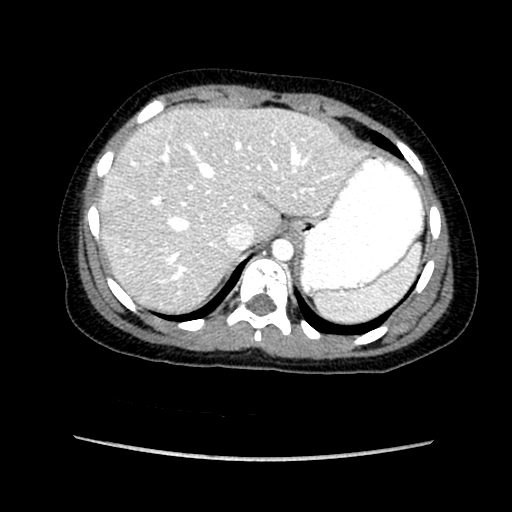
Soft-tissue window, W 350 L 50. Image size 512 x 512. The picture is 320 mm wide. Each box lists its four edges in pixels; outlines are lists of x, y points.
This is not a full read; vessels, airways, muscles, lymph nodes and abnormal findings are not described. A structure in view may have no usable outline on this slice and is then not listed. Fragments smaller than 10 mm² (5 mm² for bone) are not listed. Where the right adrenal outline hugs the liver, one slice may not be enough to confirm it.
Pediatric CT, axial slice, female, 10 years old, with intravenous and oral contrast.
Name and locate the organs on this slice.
[{"structure": "vertebral canal", "location": ["outline (256, 295) (267, 296) (272, 301) (272, 309) (270, 312) (263, 315) (258, 315) (250, 310) (250, 300)"]},
{"structure": "left lung", "location": ["left=303, top=305, right=321, bottom=326"]},
{"structure": "esophagus", "location": ["left=285, top=219, right=303, bottom=234"]},
{"structure": "liver", "location": ["outline (193, 108) (277, 108) (298, 112) (322, 121) (343, 142) (366, 152) (322, 211) (307, 217) (282, 212) (268, 235) (229, 261) (212, 289) (197, 305) (168, 313) (137, 301) (117, 281) (104, 248) (101, 206) (112, 165) (130, 137) (160, 116)"], "area": "area 136.0 cm²"},
{"structure": "spleen", "location": ["outline (416, 242) (419, 242) (421, 247) (414, 278) (399, 299) (383, 312) (364, 321) (342, 323) (325, 317) (319, 311) (314, 301) (316, 292) (322, 290) (350, 291) (364, 288) (399, 264)"], "area": "area 13.4 cm²"},
{"structure": "stomach", "location": ["outline (369, 155) (390, 160) (412, 178) (423, 204) (422, 229) (404, 255) (372, 282) (347, 289) (318, 288) (307, 295) (300, 282) (300, 235) (305, 223) (328, 208) (351, 172)"], "area": "area 45.4 cm²"},
{"structure": "bone", "location": ["outline (92, 206) (97, 210) (99, 218) (99, 231) (97, 237) (92, 233) (87, 219) (88, 211)", "outline (107, 152) (111, 152) (113, 154) (112, 163) (107, 173) (100, 176) (97, 172) (97, 165) (101, 158)", "outline (108, 279) (113, 280) (129, 296) (134, 305) (134, 310) (124, 305) (115, 296) (108, 285)", "outline (154, 101) (160, 102) (163, 108) (145, 121) (140, 123) (138, 122) (137, 118) (142, 110)", "left=179, top=319, right=203, bottom=330", "outline (259, 259) (276, 263) (283, 270) (286, 277) (285, 315) (290, 325) (288, 334) (284, 334) (273, 323) (256, 328) (246, 320) (239, 320) (232, 324) (229, 324) (227, 321) (229, 316) (242, 304) (247, 310) (257, 316) (267, 315) (277, 309) (276, 304) (267, 293) (269, 288) (266, 285) (262, 287) (261, 292) (256, 293) (246, 301) (241, 299) (240, 292) (244, 273) (252, 262)", "left=254, top=331, right=261, bottom=341", "left=301, top=321, right=319, bottom=339", "outline (383, 326) (387, 329) (378, 338) (367, 343) (357, 344) (355, 342) (359, 337)", "outline (398, 142) (406, 146) (418, 159) (422, 167) (421, 173) (414, 169) (406, 159) (398, 146)", "outline (429, 261) (433, 262) (434, 267) (427, 283) (419, 292) (416, 289) (416, 287) (423, 269)", "outline (432, 207) (435, 207) (437, 209) (440, 216) (440, 230) (437, 237) (433, 236) (429, 224) (429, 213)"]},
{"structure": "body surface (skin)", "location": ["outline (196, 68) (231, 68) (338, 80) (383, 96) (411, 118) (427, 136) (449, 171) (465, 206) (475, 241) (478, 263) (476, 302) (469, 322) (453, 341) (416, 361) (382, 373) (315, 375) (191, 367) (142, 359) (108, 349) (74, 324) (66, 309) (64, 274) (57, 243) (60, 209) (72, 174) (101, 128) (136, 91) (162, 76)"]}]